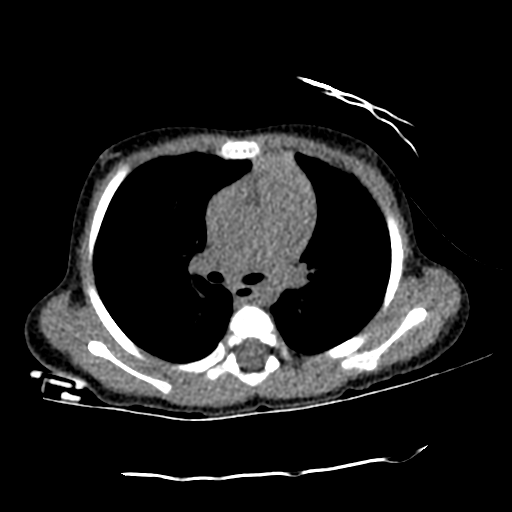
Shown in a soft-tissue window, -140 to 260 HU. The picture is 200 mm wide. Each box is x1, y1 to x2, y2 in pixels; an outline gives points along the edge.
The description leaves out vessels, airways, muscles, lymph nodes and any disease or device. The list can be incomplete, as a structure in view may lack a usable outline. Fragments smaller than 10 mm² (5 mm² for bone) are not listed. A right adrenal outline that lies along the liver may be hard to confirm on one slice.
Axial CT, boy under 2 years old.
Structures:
- Right lung: outline [185, 154, 216, 156, 226, 161, 245, 160, 249, 167, 209, 196, 203, 213, 205, 242, 191, 254, 179, 256, 189, 257, 186, 267, 189, 287, 202, 302, 206, 302, 208, 297, 198, 289, 196, 278, 199, 276, 213, 286, 221, 286, 231, 295, 231, 313, 225, 330, 206, 355, 191, 361, 171, 361, 134, 342, 110, 314, 96, 284, 94, 249, 106, 211, 121, 184, 148, 162]; x1=208 y1=273 x2=221 y2=281
- Heart: outline [272, 154, 291, 158, 313, 189, 316, 220, 307, 244, 295, 257, 274, 267, 227, 270, 213, 266, 204, 252, 207, 240, 205, 216, 210, 199, 245, 176, 259, 156]
- Esophagus: x1=233 y1=286 x2=259 y2=307
- Vertebral canal: x1=236 y1=340 x2=267 y2=368
- Left lung: outline [300, 156, 318, 160, 354, 178, 379, 211, 389, 237, 389, 274, 379, 306, 350, 337, 314, 353, 291, 347, 284, 340, 271, 311, 287, 290, 304, 289, 312, 281, 309, 276, 319, 269, 301, 259, 316, 229, 318, 199, 313, 183, 298, 161]
- Bone: outline [93, 340, 100, 341, 104, 344, 113, 356, 123, 364, 141, 374, 166, 382, 170, 385, 170, 389, 165, 393, 151, 383, 131, 374, 110, 360, 94, 355, 87, 347, 88, 344]; outline [121, 170, 125, 170, 125, 174, 113, 192, 107, 204, 90, 252, 90, 232, 99, 201, 110, 181]; outline [90, 288, 94, 290, 110, 317, 132, 343, 141, 357, 138, 357, 125, 350, 105, 327, 92, 304, 89, 294]; outline [219, 344, 223, 346, 224, 354, 223, 357, 212, 366, 213, 368, 220, 366, 231, 353, 235, 357, 239, 371, 244, 375, 263, 372, 265, 370, 266, 362, 270, 356, 273, 356, 279, 365, 260, 382, 254, 385, 250, 385, 242, 381, 236, 375, 228, 371, 221, 373, 214, 379, 210, 379, 207, 376, 207, 370, 195, 372, 179, 368, 179, 366, 203, 360, 214, 352]; x1=222 y1=141 x2=258 y2=157; x1=228 y1=306 x2=276 y2=345; outline [417, 307, 422, 307, 426, 311, 427, 314, 424, 319, 406, 330, 394, 340, 380, 354, 374, 368, 369, 370, 363, 368, 360, 369, 358, 367, 344, 368, 341, 364, 347, 358, 346, 356, 334, 358, 328, 353, 340, 344, 356, 337, 362, 337, 364, 340, 353, 352, 354, 354, 369, 352, 379, 347, 392, 336, 401, 325, 407, 314]; outline [389, 218, 391, 218, 396, 224, 401, 239, 403, 256, 398, 285, 393, 297, 389, 303, 385, 305, 385, 298, 392, 268, 392, 247, 388, 223]
- Body surface (skin): outline [272, 124, 313, 124, 332, 128, 358, 138, 385, 161, 407, 199, 419, 243, 458, 279, 465, 291, 465, 322, 445, 353, 412, 373, 355, 391, 330, 403, 227, 419, 114, 407, 102, 402, 77, 377, 52, 371, 36, 362, 26, 337, 28, 317, 66, 268, 78, 200, 96, 161, 118, 142, 148, 130, 172, 126, 252, 128]